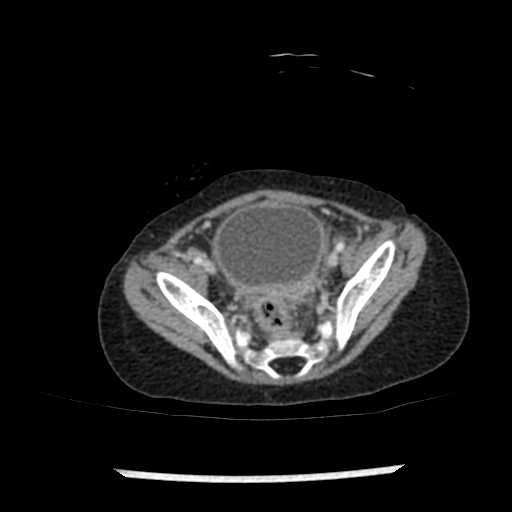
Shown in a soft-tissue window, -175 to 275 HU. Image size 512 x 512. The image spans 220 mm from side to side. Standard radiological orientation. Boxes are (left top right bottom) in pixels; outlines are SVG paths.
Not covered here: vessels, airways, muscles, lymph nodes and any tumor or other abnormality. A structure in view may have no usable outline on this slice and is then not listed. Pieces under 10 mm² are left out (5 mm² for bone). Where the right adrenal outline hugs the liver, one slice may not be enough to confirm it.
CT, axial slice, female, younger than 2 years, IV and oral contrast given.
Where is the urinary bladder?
Outline M259 202L301 206L315 215L323 227L324 245L318 271L308 284L294 292L244 293L224 277L212 255L213 239L223 220L238 209Z.
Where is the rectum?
At (252 295 293 339).
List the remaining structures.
Skeleton: outline M160 272L168 273L181 280L212 304L220 313L235 352L233 355L235 364L230 363L224 357L204 330L177 309L165 296L157 281V275Z; (236 332 248 346); outline M387 241L394 246L390 266L358 312L353 329L341 348L334 337L329 339L327 354L301 375L299 374L305 367L306 359L298 354L279 355L267 363L278 377H272L265 370L244 361L242 353L246 348L262 353L272 343L288 340L295 334L311 346L316 344L322 336L318 326L326 320L335 324L338 299L346 284Z
Outer skin contour: outline M246 170L291 171L358 182L390 196L408 214L421 219L455 258L465 286L467 321L451 352L422 373L370 391L319 399L260 403L198 401L153 395L127 383L110 362L100 332V307L110 275L155 218L218 179Z